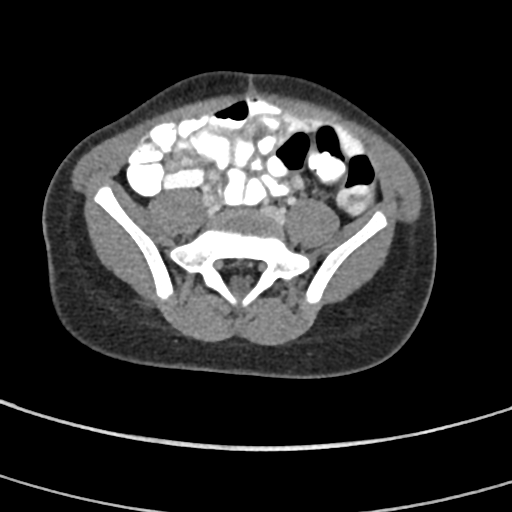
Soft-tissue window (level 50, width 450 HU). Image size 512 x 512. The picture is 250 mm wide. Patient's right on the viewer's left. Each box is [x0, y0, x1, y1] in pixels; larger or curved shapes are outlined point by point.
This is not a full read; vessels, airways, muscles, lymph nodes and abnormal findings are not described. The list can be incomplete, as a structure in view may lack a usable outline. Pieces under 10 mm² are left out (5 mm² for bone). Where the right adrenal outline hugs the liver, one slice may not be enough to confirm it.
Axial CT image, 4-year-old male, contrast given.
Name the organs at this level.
Small intestine and large intestine.
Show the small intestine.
Outline 253,95 300,118 321,122 311,131 298,128 289,132 265,160 264,168 270,177 280,180 299,175 304,189 240,206 222,203 209,181 161,189 152,195 145,195 132,187 127,176 128,159 148,129 163,122 202,116 229,102; 30.6 cm².
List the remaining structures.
- Large intestine: outline 320,124 330,124 335,128 346,157 366,153 373,161 376,174 373,202 355,217 336,204 335,197 341,178 327,186 306,165 290,177 275,177 268,171 267,160 288,135 297,130 313,132; 12.5 cm²
- Bones: outline 105,186 111,190 126,215 156,247 165,266 172,287 172,292 166,298 163,299 157,294 154,278 147,260 134,239 95,201 94,198 96,194; outline 209,230 242,236 276,238 292,253 304,256 309,265 289,279 276,278 244,305 243,300 256,286 267,264 261,259 248,257 216,259 212,266 235,299 232,303 207,285 200,272 188,271 170,255 175,248 191,243; outline 378,211 384,216 386,224 355,248 341,262 328,280 321,297 314,303 309,302 306,295 308,288 328,255 356,234
- Skin surface: outline 212,70 287,73 319,82 355,103 386,127 422,167 431,190 435,215 433,285 414,331 400,349 381,363 356,373 322,379 235,376 151,367 98,353 75,339 60,322 49,292 42,229 44,200 56,170 70,151 96,130 171,84